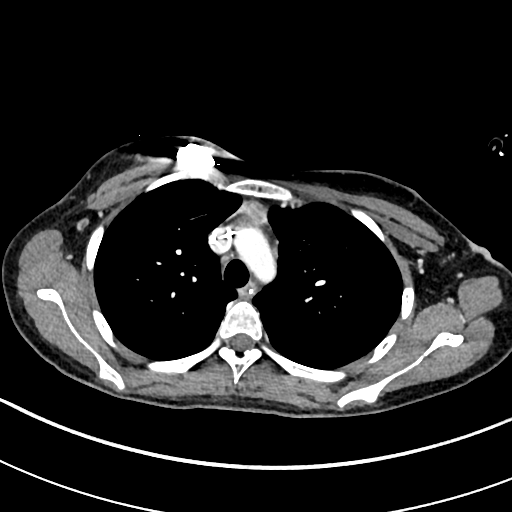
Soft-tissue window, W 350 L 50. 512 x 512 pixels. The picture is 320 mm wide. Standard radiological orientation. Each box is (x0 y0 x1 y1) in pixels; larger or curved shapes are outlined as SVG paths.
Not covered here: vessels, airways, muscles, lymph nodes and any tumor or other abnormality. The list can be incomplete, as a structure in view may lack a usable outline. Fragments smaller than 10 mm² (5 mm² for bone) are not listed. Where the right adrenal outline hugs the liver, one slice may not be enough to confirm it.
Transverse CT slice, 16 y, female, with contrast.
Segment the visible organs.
[{"structure": "right lung", "location": ["outline M180 180H201L219 192H229L240 198L238 207L207 233V245L217 258L221 280H224L226 267L233 260H238L243 265V283L234 288L236 297L226 303L213 338L206 346L183 357L154 359L131 349L112 330L96 293L94 266L102 239L116 217L144 194Z"]},
{"structure": "thymus", "location": ["outline M244 200L256 201L266 209L264 219L262 222L244 212H239L229 219L225 220L241 206Z"]},
{"structure": "spinal canal", "location": ["outline M238 333H244L251 338L252 344L249 349L240 351L232 348L230 341L232 337Z"]},
{"structure": "esophagus", "location": ["(239 282 258 298)"]},
{"structure": "left lung", "location": ["outline M318 202L334 206L370 230L391 255L401 277L399 311L381 340L359 357L328 369L305 365L283 355L270 341L258 308V294L278 275L280 240L268 218L271 209L297 210Z with a hole M317 279H324L326 282L322 286H315L313 284Z"]},
{"structure": "skeleton", "location": ["outline M47 288L53 289L59 294L67 318L77 334L120 376L123 382V387L121 389L110 379H106L100 376V365L96 356L78 339L71 330L64 318L61 308L55 302L51 300H44L37 295V291L39 289Z", "outline M100 227L102 228L103 232L95 254L93 265L91 268H89L86 263V253L88 244L94 232Z", "outline M94 311L99 312L106 321L111 331L112 341L114 345L109 344L101 335L93 317Z", "(148 172 182 189)", "outline M216 340H218L217 346L208 355L196 362L184 372H160L151 369L149 366L154 362L179 360L197 354L208 348Z", "outline M244 301L247 302L257 314L261 329L260 337L258 339H254L244 332H238L229 337L223 338L219 332L222 323L228 313V305L232 303L231 305L233 307L237 303Z", "outline M223 347L233 350L234 355L238 358H242L246 350L256 349L261 354L241 373L238 380L234 382V373L231 366L219 353V351Z", "outline M245 180H255L274 184L287 191L290 197L284 203L280 198L240 193L226 188L231 184Z", "outline M265 348L297 364L317 370L341 372L344 375L335 381L327 382L292 375L281 366L265 350Z", "outline M442 332L460 335L463 339L461 343L457 346L444 345L432 350L416 365L392 378L379 391L376 398L372 402L366 401L364 399H353L342 406L338 404V400L344 395L355 390L375 384L384 378L399 372L411 365L417 359V357L420 356L431 345L438 334Z", "outline M353 211L362 212L368 216L380 230L383 239H381L370 228L357 218L353 214Z", "outline M392 334L395 335V341L392 346L379 359L374 362H371L370 360L374 355L376 347L386 337Z", "outline M406 288H411L413 291V303L411 311L407 317L403 318L402 295Z"]},
{"structure": "outer skin contour", "location": ["outline M156 137L206 140L245 164L300 171L359 170L410 188L463 235L510 268V357L478 379L424 401L374 415L324 416L318 419L238 410L166 409L107 395L62 374L47 363L16 328L1 296V255L31 220L65 196L106 153L135 140Z"]}]